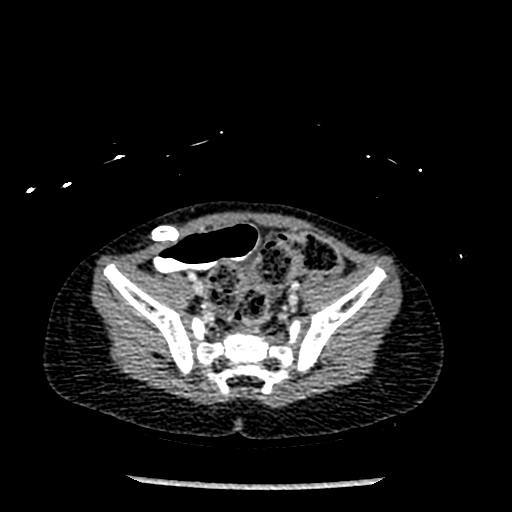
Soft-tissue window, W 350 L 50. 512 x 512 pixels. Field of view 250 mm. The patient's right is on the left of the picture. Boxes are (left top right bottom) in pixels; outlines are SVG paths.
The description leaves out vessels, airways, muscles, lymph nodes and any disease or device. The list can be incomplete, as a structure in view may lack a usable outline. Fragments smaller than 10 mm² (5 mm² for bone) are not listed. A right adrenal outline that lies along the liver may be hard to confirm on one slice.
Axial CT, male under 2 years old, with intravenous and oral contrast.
Anatomy:
[{"structure": "small intestine", "location": ["outline M239 221L252 222L257 226L261 235L257 248L247 262L243 264L231 258H223L202 272L179 269L159 273L154 269L152 259L155 253L188 232Z"]},
{"structure": "large intestine", "location": ["outline M271 230L318 234L339 250L343 258L342 269L337 273H305L294 277L281 296L270 302L271 318L264 323L243 325L212 313L204 300V281L208 272L222 260H231L243 267L248 265Z"]},
{"structure": "bones", "location": ["outline M110 264H113L124 277L144 293L178 314L192 353L191 358L193 362L188 372L185 373L178 366L159 328L131 305L104 274V270Z", "(191 317 204 339)", "outline M236 334L245 336L250 335L260 338L262 342L267 344L269 349L273 346L281 348L287 347L291 350L293 359L289 365L284 366L279 358L269 354L268 348L266 350V356L256 362L239 361L236 363L223 353L214 357L208 364H204L200 361L197 355V348L201 343L205 342L210 345L220 343L223 345L224 340L228 336Z", "outline M247 365L258 366L261 370H266L271 373H277L281 370H284L287 376L275 382L268 393H264L262 389L266 382L262 378L256 375L234 373L225 379V384L228 388V391L227 393H224L222 392L216 381L211 379L208 375L209 373L217 375L226 370H233L238 366Z", "(290 320 299 343)", "outline M376 267L383 270L384 278L363 305L333 331L321 348L315 361L305 370L298 369L301 344L311 326L312 316L350 292L371 274Z"]},
{"structure": "skin surface", "location": ["outline M213 200L294 206L359 230L388 247L425 288L441 327L443 361L428 396L412 410L373 425L329 435L275 440L192 437L155 431L61 397L46 378L42 353L52 304L70 273L86 257L128 230L172 210Z"]}]